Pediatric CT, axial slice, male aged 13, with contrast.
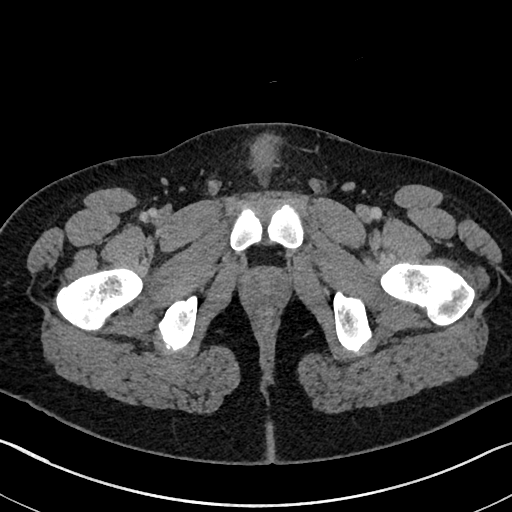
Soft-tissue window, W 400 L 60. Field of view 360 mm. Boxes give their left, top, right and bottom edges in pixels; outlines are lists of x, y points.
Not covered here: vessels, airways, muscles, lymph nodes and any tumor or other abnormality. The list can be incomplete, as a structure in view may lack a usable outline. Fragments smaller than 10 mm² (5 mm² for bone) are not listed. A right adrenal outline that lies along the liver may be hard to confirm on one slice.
Anatomy:
| Structure | Location |
|---|---|
| Rectum | outline (261, 305) (271, 305) (277, 309) (277, 316) (272, 323) (262, 323) (256, 318) (256, 308) |
| Prostate | outline (257, 266) (274, 266) (282, 269) (286, 273) (288, 277) (288, 286) (286, 295) (282, 301) (278, 303) (254, 303) (247, 299) (244, 290) (245, 272) (248, 269) |
| Right proximal femur | outline (115, 268) (128, 268) (141, 278) (143, 288) (140, 294) (111, 313) (99, 330) (85, 331) (69, 323) (56, 307) (56, 296) (60, 288) (78, 277) |
| Left proximal femur | outline (400, 263) (442, 265) (450, 268) (460, 274) (474, 289) (473, 303) (452, 324) (439, 326) (433, 323) (422, 306) (397, 299) (382, 289) (379, 281) (381, 276) (393, 265) |
| Other bones | outline (193, 296) (197, 300) (197, 307) (191, 338) (184, 346) (180, 348) (173, 349) (168, 347) (163, 339) (159, 324) (163, 319) (166, 311) (175, 302) (185, 301); outline (245, 210) (250, 210) (258, 219) (261, 225) (261, 236) (257, 241) (251, 243) (240, 250) (237, 250) (233, 248) (230, 244) (230, 237) (236, 221); outline (284, 205) (289, 206) (295, 212) (301, 226) (302, 239) (300, 244) (296, 247) (287, 247) (271, 239) (268, 233) (268, 227) (273, 215); outline (339, 292) (347, 298) (359, 300) (365, 310) (371, 335) (356, 351) (346, 348) (338, 339) (336, 333) (334, 297) |
| Skin surface | outline (258, 122) (308, 126) (372, 150) (427, 160) (470, 178) (510, 207) (511, 397) (431, 435) (374, 453) (305, 465) (235, 467) (178, 461) (118, 447) (71, 429) (21, 401) (0, 394) (1, 223) (38, 190) (89, 166) (116, 158) (158, 154) (210, 130) |